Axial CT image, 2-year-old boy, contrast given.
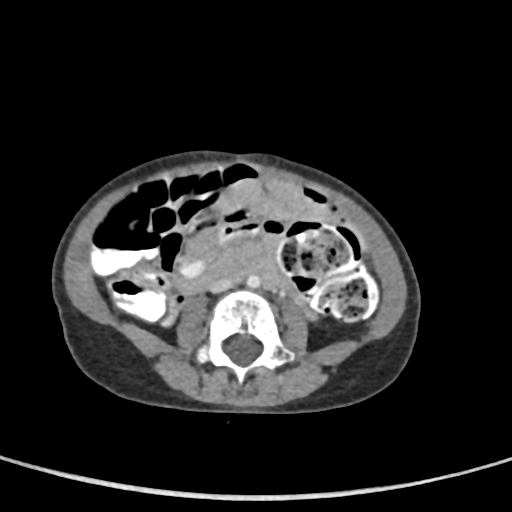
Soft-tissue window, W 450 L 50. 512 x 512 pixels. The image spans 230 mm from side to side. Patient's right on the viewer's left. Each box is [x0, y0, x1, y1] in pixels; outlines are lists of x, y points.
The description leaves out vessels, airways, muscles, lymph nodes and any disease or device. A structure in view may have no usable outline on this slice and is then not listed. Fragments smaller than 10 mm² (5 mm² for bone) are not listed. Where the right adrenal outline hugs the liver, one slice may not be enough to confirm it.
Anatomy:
| Organ or tissue | Where |
|---|---|
| Large intestine | outline 130,190 135,190 147,203 150,227 161,235 157,257 153,261 136,264 129,270 131,276 164,293 167,308 156,323 117,310 110,301 105,281 93,272 88,259 88,241 94,226 108,206; outline 297,219 348,224 358,230 365,246 365,269 379,288 378,304 372,315 346,322 319,313 307,304 281,269 277,258 287,227 |
| Small intestine | outline 236,161 321,190 348,217 349,222 346,223 295,217 285,227 277,246 275,261 279,269 319,317 315,321 309,320 285,290 278,286 267,289 259,275 250,275 239,284 228,277 219,279 195,295 171,327 165,327 160,322 168,311 167,295 158,286 131,272 135,266 157,260 163,237 152,226 151,206 136,185 151,178 216,168 |
| Bones | outline 235,292 256,294 267,303 273,315 279,340 293,353 292,361 273,367 255,365 264,347 262,342 249,331 232,333 220,344 222,351 229,359 235,365 245,369 241,378 231,367 217,365 210,359 200,359 200,352 210,345 210,324 217,305 |
| Skin surface | outline 198,150 236,155 272,154 311,166 353,188 386,219 407,252 420,295 413,348 391,383 364,400 334,409 283,414 212,413 159,407 121,397 99,385 80,368 66,343 52,292 52,267 64,231 85,201 116,176 156,158 |